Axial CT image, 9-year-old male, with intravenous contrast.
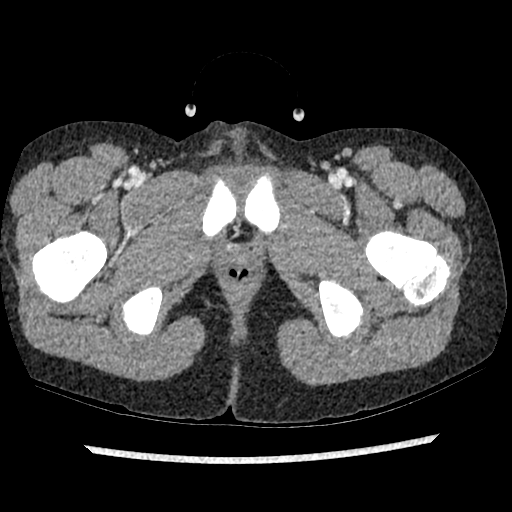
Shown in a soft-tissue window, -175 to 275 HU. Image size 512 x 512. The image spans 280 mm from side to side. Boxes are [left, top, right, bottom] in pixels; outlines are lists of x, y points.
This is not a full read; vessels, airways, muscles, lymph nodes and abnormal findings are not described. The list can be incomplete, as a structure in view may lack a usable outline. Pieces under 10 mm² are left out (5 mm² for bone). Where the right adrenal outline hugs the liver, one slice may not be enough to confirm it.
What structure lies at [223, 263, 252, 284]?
Rectum.
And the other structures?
Right proximal femur: outline 81,232 93,234 103,242 107,251 106,260 76,296 66,302 56,301 50,298 36,281 32,266 34,254 51,242; about 11.0 cm² on this slice
Left proximal femur: outline 380,232 394,232 424,241 437,250 447,265 449,274 445,285 424,305 416,306 410,303 401,289 369,262 365,252 366,245 375,234; about 12.0 cm² on this slice
Other bones: [123, 287, 162, 334]; [202, 179, 236, 236]; [244, 176, 280, 232]; [319, 280, 362, 337]
Outer skin contour: outline 83,121 127,122 171,137 186,136 216,122 251,122 297,138 352,128 387,127 412,130 436,140 471,173 495,227 507,286 507,304 491,351 468,371 417,395 378,409 309,423 250,423 231,417 165,419 81,397 39,381 28,370 20,354 1,298 1,212 27,146 50,130